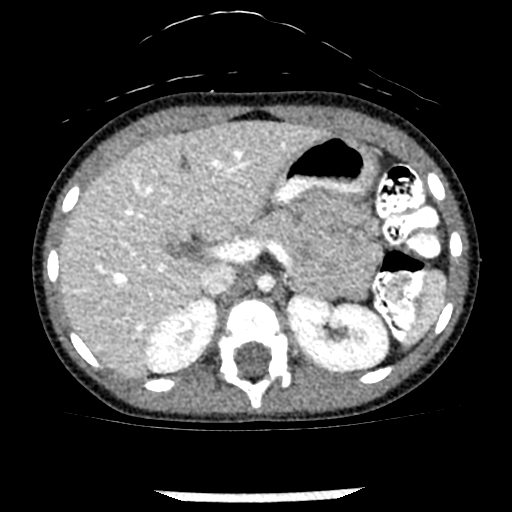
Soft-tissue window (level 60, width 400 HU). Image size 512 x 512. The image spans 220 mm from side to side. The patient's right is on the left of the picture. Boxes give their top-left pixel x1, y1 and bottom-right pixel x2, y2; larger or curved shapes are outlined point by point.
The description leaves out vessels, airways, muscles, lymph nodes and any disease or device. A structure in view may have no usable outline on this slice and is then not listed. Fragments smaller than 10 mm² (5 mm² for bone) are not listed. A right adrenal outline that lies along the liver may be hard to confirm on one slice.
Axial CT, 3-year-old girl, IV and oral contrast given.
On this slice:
- Liver: outline [244, 120, 306, 125, 328, 133, 303, 145, 288, 157, 257, 214, 234, 235, 210, 240, 195, 233, 185, 243, 165, 246, 171, 258, 194, 260, 203, 265, 200, 295, 170, 307, 148, 329, 143, 343, 147, 375, 135, 379, 114, 372, 81, 339, 64, 310, 59, 256, 62, 235, 72, 211, 90, 183, 138, 144, 168, 134]; area 61.8 cm²
- Spleen: outline [433, 268, 441, 271, 446, 277, 446, 290, 441, 311, 426, 333, 411, 348, 403, 351, 402, 346, 418, 315, 426, 273]; area 3.0 cm²
- Stomach: outline [330, 136, 352, 138, 377, 154, 380, 170, 369, 195, 362, 201, 346, 201, 332, 197, 322, 189, 313, 189, 290, 206, 273, 205, 275, 186, 290, 159, 304, 148]; area 9.8 cm²
- Pancreas: outline [277, 209, 284, 209, 289, 212, 300, 258, 307, 264, 323, 270, 331, 278, 338, 291, 336, 297, 319, 298, 299, 291, 292, 284, 289, 277, 291, 263, 289, 255, 272, 240, 257, 236, 237, 237, 238, 233, 244, 228]; area 5.3 cm²
- Small bowel: outline [313, 191, 323, 192, 341, 202, 366, 203, 377, 218, 382, 252, 364, 301, 343, 298, 332, 276, 300, 254, 296, 227, 289, 210]; area 12.5 cm²
- Large bowel: outline [395, 162, 409, 165, 422, 179, 437, 211, 442, 236, 440, 259, 424, 274, 415, 319, 400, 343, 393, 338, 386, 322, 374, 308, 371, 291, 385, 251, 374, 196, 382, 173]; area 15.7 cm²
- Right kidney: outline [199, 298, 210, 298, 217, 312, 215, 329, 208, 346, 197, 360, 183, 369, 172, 373, 158, 373, 152, 370, 145, 355, 148, 334, 168, 312]; area 7.2 cm²
- Left kidney: outline [297, 295, 313, 298, 331, 308, 343, 303, 368, 308, 385, 326, 389, 339, 387, 355, 374, 366, 361, 371, 332, 372, 317, 366, 300, 349, 288, 322, 287, 303]; area 10.9 cm²
- Bone: x1=47 y1=251 x2=58 y2=280; x1=62 y1=186 x2=79 y2=211; x1=71 y1=333 x2=98 y2=366; x1=145 y1=379 x2=173 y2=391; outline [245, 300, 257, 300, 268, 306, 275, 314, 279, 331, 287, 339, 286, 370, 289, 374, 289, 383, 286, 386, 282, 384, 280, 376, 272, 379, 270, 377, 268, 368, 272, 356, 268, 346, 251, 340, 233, 351, 233, 360, 237, 368, 236, 375, 241, 380, 251, 384, 263, 380, 269, 381, 261, 394, 258, 407, 252, 405, 244, 390, 226, 380, 220, 369, 222, 357, 219, 342, 222, 337, 231, 334, 226, 326, 228, 317, 231, 310]; x1=361 y1=368 x2=390 y2=383; x1=428 y1=174 x2=444 y2=199; x1=436 y1=304 x2=452 y2=332; x1=450 y1=232 x2=461 y2=256
- Body surface (skin): outline [199, 90, 330, 90, 354, 94, 377, 102, 409, 120, 447, 160, 464, 190, 475, 224, 479, 248, 477, 288, 469, 317, 455, 346, 440, 366, 414, 389, 384, 407, 341, 419, 178, 423, 131, 417, 112, 409, 86, 389, 62, 363, 44, 330, 32, 275, 36, 227, 52, 184, 77, 149, 119, 113, 157, 96]